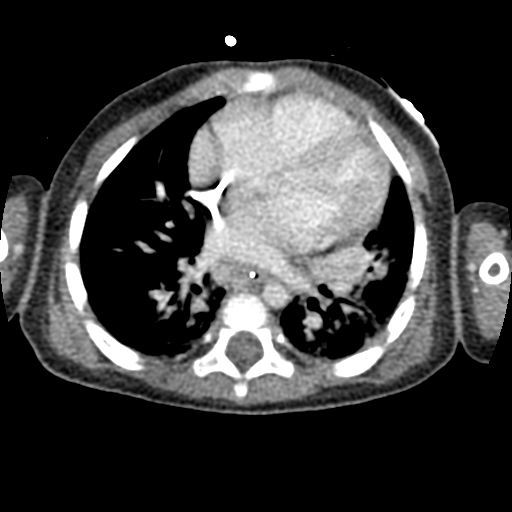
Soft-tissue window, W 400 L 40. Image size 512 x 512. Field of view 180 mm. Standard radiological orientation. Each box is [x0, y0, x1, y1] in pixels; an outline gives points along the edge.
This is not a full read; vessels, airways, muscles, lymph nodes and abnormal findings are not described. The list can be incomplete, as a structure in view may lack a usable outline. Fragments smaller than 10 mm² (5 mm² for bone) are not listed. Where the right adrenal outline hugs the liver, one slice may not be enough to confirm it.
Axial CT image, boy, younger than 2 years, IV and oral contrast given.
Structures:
Right lung: outline 214,98 222,98 223,104 205,119 191,138 185,163 189,186 179,198 191,221 198,215 203,221 201,242 195,253 177,258 177,276 171,286 160,281 146,292 154,309 153,323 167,320 174,312 185,311 183,332 176,341 169,340 165,349 146,352 121,341 92,307 81,261 86,220 108,177 145,137 178,112 with a hole 157,179 165,182 170,199 163,204 152,199 with a hole 135,239 145,241 159,252 145,254 133,243
Heart: outline 297,90 318,94 345,110 367,131 389,160 390,177 381,212 375,223 361,235 299,257 253,264 220,254 205,240 211,213 189,194 187,188 192,139 221,107 237,96 278,97
Vertebral canal: [225, 330, 263, 371]
Esophagus: [233, 262, 269, 289]
Left lung: outline 395,176 403,183 413,219 411,261 401,297 385,323 353,353 328,358 300,350 280,325 280,315 287,306 297,303 304,307 312,298 321,311 334,303 349,310 365,286 384,274 384,260 363,243 380,218 390,181 with a hole 306,309 322,314 322,325 318,329 308,331 305,328 302,320
Bone: [0, 232, 7, 260]; [65, 262, 86, 310]; [69, 202, 86, 250]; outline 87,322 91,322 98,326 121,345 134,352 138,358 136,363 141,367 139,369 128,369 115,363 98,347 91,338 86,327; outline 132,138 134,139 134,142 125,155 106,176 98,181 97,178 103,165 120,147; outline 240,295 255,297 262,305 265,319 260,327 270,331 273,348 282,359 292,365 293,371 289,376 265,372 249,378 246,377 246,373 251,367 263,357 264,350 259,338 253,332 245,329 238,330 231,335 224,349 224,355 235,367 239,377 220,370 210,371 204,375 198,375 195,372 194,363 214,347 219,339 220,331 229,327 224,320 226,315 224,310 230,300 238,298; [244, 73, 273, 90]; outline 376,346 380,347 382,349 382,352 367,369 351,376 340,376 335,373 335,365 337,363; outline 370,121 374,122 381,128 400,155 405,163 405,166 411,178 411,181 409,183 407,183 404,180 380,146 372,130; [388, 297, 414, 342]; [411, 224, 426, 287]; [479, 252, 508, 284]
Body surface (skin): outline 219,57 227,60 241,57 320,59 348,66 378,80 398,106 441,150 456,212 476,201 510,211 511,282 507,301 510,311 494,342 484,353 469,356 458,343 446,365 403,391 347,406 264,415 208,412 145,401 68,381 43,365 16,322 1,306 4,300 0,282 0,229 4,209 1,201 16,183 26,178 35,177 47,190 56,165 73,141 101,109 122,93 172,68